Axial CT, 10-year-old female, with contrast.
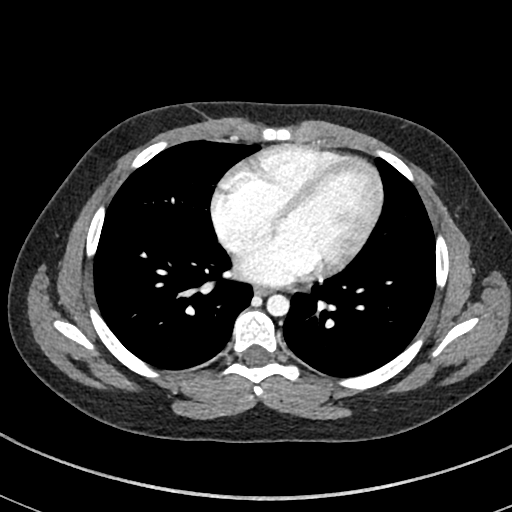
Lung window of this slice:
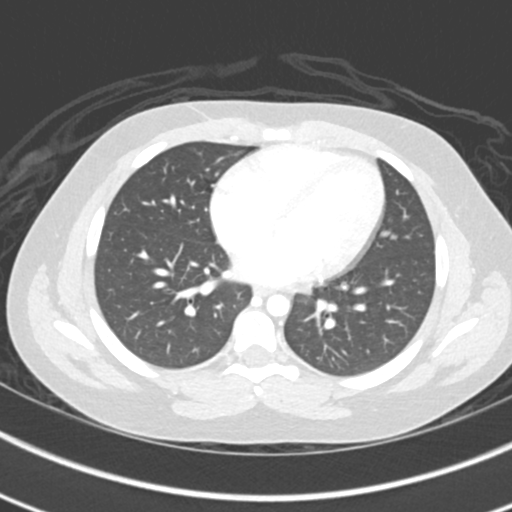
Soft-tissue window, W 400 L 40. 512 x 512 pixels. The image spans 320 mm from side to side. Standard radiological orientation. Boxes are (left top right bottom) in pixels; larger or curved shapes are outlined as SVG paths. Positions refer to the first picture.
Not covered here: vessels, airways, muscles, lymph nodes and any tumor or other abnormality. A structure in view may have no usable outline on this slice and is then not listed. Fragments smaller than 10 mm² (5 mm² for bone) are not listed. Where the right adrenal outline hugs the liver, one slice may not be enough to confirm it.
On this slice:
[{"structure": "spinal canal", "location": ["(243 344 267 367)"]},
{"structure": "right lung", "location": ["outline M201 140L256 148L211 184L213 191L209 199V219L215 240L229 259V266L221 272V279L248 284L251 298L233 320L229 338L212 357L188 367L169 369L141 359L110 328L96 298L94 259L108 207L129 177L161 152L185 142Z with a hole M157 267L169 273L159 276L154 271Z with a hole M210 277L217 279L218 283L206 296L198 293L190 298L175 299L177 292L200 285Z with a hole M157 281L165 285L155 288L153 285Z with a hole M189 303L196 310L194 316H187L183 311Z"]},
{"structure": "left lung", "location": ["outline M378 159L384 160L411 183L425 209L435 245L433 296L419 328L394 357L356 375H331L313 367L290 348L284 338V323L295 294L309 296L314 287L323 286L327 280L339 276L370 244L384 209V184L376 164Z with a hole M357 287L366 290L355 294L353 291Z with a hole M318 299H325L338 307L335 312L322 311L319 326L315 318L306 319L315 311Z with a hole M357 303L366 308L362 312L355 310L353 307Z with a hole M330 315L336 324L326 330L323 322Z"]},
{"structure": "heart", "location": ["outline M286 142L326 146L365 158L376 167L383 192L377 220L350 261L323 279L292 288L275 287L240 277L218 239L210 214L212 195L232 167L263 148Z"]},
{"structure": "esophagus", "location": ["(254 285 276 296)"]},
{"structure": "bones", "location": ["outline M56 321L64 322L74 326L80 331L92 345V347L90 349L65 335L55 326L54 323Z", "outline M100 208L103 209V221L95 250L93 253L89 255L86 248L88 230L91 221Z", "outline M91 310H93L99 316L118 341L130 353L140 360L148 369L155 373V376L152 377L143 375L132 370L121 362L108 349L94 327L90 314Z", "outline M160 142H164L165 146L147 161L136 167L132 164L136 157L142 151Z", "outline M272 363H276L285 367H295L298 373L296 378L290 379L279 373H274L258 382H254L237 373H224L233 364H239L247 368H260Z", "(235 311 275 352)", "(254 386 262 395)", "(264 129 289 139)", "outline M418 341H421V344L410 361L397 373L381 383L363 389L348 387L341 383L349 379L364 376L377 370L392 361Z", "outline M379 151L389 153L399 159L408 168L412 178H408L399 171L391 163L382 157L378 153Z", "outline M473 318H476L477 321L469 330L448 342L437 355L435 356L433 354L452 328L458 324Z", "(436 237 448 285)"]},
{"structure": "skin surface", "location": ["outline M216 101L335 104L365 108L419 124L445 142L510 224V367L461 403L418 427L388 437L347 443H226L138 435L94 419L42 381L20 355L8 323L10 279L32 226L80 159L115 126L132 116L163 106Z"]}]